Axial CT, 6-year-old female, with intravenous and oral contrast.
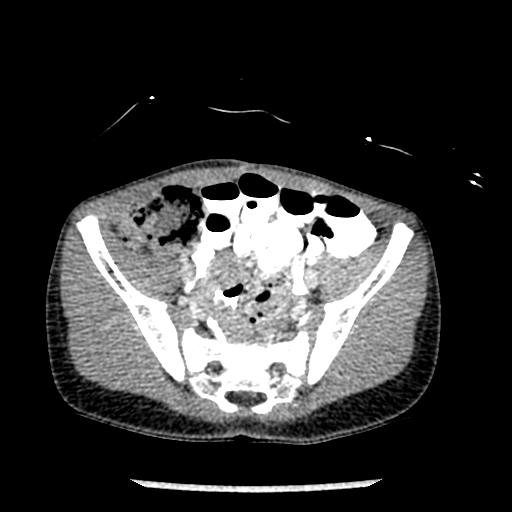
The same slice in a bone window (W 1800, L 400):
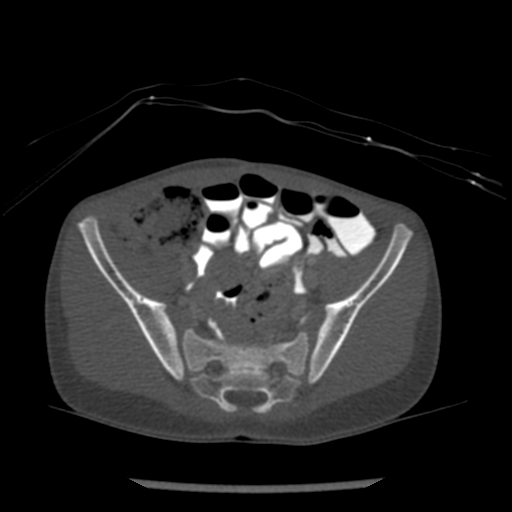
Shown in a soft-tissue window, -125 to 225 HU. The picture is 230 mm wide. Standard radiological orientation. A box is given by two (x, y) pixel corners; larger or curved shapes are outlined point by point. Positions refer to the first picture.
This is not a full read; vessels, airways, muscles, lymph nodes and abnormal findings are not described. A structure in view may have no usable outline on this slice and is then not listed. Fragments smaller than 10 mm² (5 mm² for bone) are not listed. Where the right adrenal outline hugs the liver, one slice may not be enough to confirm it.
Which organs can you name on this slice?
Small intestine and large intestine.
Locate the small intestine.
Outline (247, 173) (257, 174) (285, 188) (326, 193) (349, 200) (364, 211) (375, 228) (376, 239) (366, 251) (327, 269) (307, 297) (292, 295) (293, 272) (287, 264) (263, 270) (245, 290) (242, 303) (229, 321) (229, 331) (222, 338) (207, 330) (192, 310) (188, 289) (182, 281) (181, 264) (203, 240) (207, 203) (201, 195) (202, 188).
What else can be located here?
- Large intestine: outline (165, 185) (190, 186) (205, 202) (207, 220) (200, 245) (192, 254) (144, 251) (128, 244) (116, 231) (118, 218) (130, 203); (240, 265)-(293, 326)
- Bones: outline (89, 215) (97, 219) (104, 245) (113, 263) (130, 285) (145, 296) (166, 304) (165, 311) (175, 328) (178, 351) (183, 361) (182, 380) (174, 378) (163, 367) (148, 345) (126, 303) (91, 258) (77, 226) (78, 222); outline (188, 328) (202, 338) (220, 343) (225, 341) (229, 345) (255, 344) (260, 347) (291, 341) (300, 331) (305, 331) (309, 350) (304, 372) (298, 377) (301, 383) (294, 388) (290, 401) (279, 402) (265, 413) (252, 409) (267, 400) (264, 392) (227, 390) (224, 398) (237, 407) (235, 411) (227, 412) (213, 400) (202, 397) (190, 381) (190, 378) (202, 373) (218, 377) (227, 369) (219, 360) (212, 360) (199, 371) (188, 370) (182, 348) (183, 333) with a hole (273, 361) (286, 365) (287, 371) (282, 380) (265, 371); outline (400, 222) (412, 231) (400, 262) (389, 279) (359, 310) (350, 332) (320, 378) (309, 383) (307, 377) (310, 354) (316, 342) (316, 333) (326, 313) (324, 306) (328, 302) (343, 299) (355, 291) (368, 277) (383, 256) (394, 226)
- Skin surface: outline (205, 159) (230, 159) (256, 166) (291, 168) (348, 190) (389, 200) (407, 208) (419, 219) (433, 251) (440, 291) (441, 329) (432, 377) (419, 399) (403, 414) (368, 431) (312, 444) (276, 444) (241, 439) (190, 442) (144, 435) (90, 419) (63, 399) (54, 382) (48, 358) (45, 297) (52, 257) (64, 222) (77, 205) (93, 195)